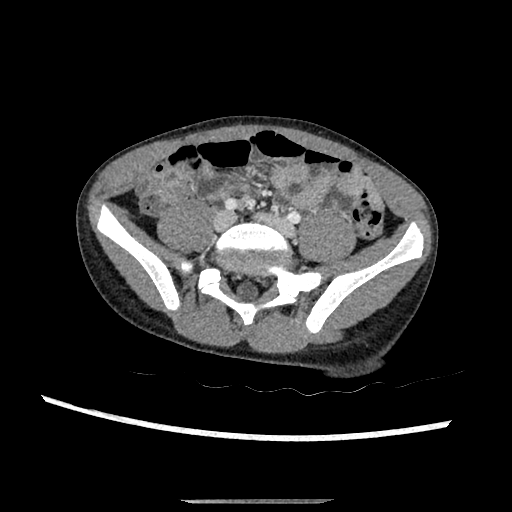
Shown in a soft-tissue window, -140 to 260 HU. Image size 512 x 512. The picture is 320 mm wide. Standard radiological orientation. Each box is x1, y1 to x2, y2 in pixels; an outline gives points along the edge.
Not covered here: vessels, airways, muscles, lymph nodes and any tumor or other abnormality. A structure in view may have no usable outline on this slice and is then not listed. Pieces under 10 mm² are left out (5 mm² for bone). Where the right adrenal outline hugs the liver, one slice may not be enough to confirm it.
Axial CT, male aged 10, IV contrast given.
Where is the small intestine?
Outline [263, 129, 277, 130, 302, 145, 356, 163, 372, 181, 385, 209, 376, 207, 369, 188, 363, 184, 348, 213, 332, 209, 285, 213, 272, 201, 275, 191, 269, 184, 245, 177, 242, 179, 257, 192, 256, 195, 235, 195, 219, 201, 189, 196, 174, 201, 158, 216, 149, 215, 140, 204, 134, 191, 137, 184, 180, 146, 245, 138].
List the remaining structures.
Large intestine: x1=351 y1=186 x2=383 y2=240
Bones: outline [103, 205, 138, 243, 155, 255, 167, 268, 179, 300, 179, 305, 175, 309, 169, 309, 166, 306, 158, 289, 143, 266, 127, 250, 97, 228]; x1=181 y1=263 x2=191 y2=270; outline [209, 268, 214, 268, 219, 271, 220, 279, 218, 282, 218, 287, 225, 295, 238, 303, 250, 303, 257, 308, 251, 323, 245, 324, 239, 313, 232, 307, 216, 297, 203, 293, 201, 289, 198, 287, 200, 273, 203, 270]; x1=217 y1=223 x2=287 y2=250; outline [274, 266, 281, 267, 287, 272, 290, 272, 294, 275, 300, 275, 310, 272, 318, 273, 321, 276, 320, 282, 308, 291, 299, 291, 295, 297, 295, 301, 291, 303, 263, 307, 262, 306, 264, 304, 271, 301, 279, 295, 279, 290, 276, 285, 278, 277, 274, 273, 269, 271, 269, 269]; outline [412, 222, 415, 223, 423, 237, 421, 255, 390, 266, 358, 286, 338, 304, 318, 331, 311, 332, 306, 326, 306, 320, 315, 303, 331, 282, 339, 275, 361, 270, 383, 259, 399, 243]
Skin surface: outline [227, 116, 291, 118, 334, 130, 390, 164, 415, 184, 430, 203, 437, 222, 437, 252, 427, 289, 404, 332, 374, 367, 356, 374, 331, 375, 191, 349, 148, 333, 125, 320, 104, 300, 92, 282, 80, 253, 76, 231, 78, 200, 91, 176, 115, 154, 138, 142, 196, 122]